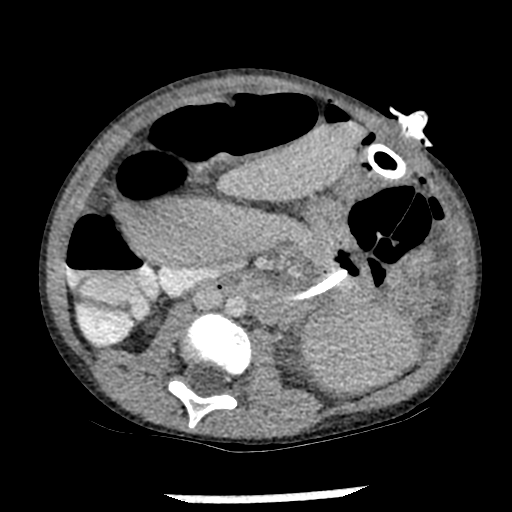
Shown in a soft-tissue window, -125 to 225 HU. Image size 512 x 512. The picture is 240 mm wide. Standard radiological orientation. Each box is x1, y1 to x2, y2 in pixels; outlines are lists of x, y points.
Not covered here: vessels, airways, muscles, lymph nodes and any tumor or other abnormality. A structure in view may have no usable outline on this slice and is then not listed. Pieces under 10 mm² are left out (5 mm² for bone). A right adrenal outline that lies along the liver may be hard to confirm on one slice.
Transverse CT slice, boy aged 5, IV contrast given.
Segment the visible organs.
Large bowel: outline [242, 90, 309, 93, 319, 106, 319, 121, 302, 137, 273, 150, 249, 157, 218, 160, 174, 191, 292, 216, 314, 235, 324, 260, 310, 261, 293, 244, 284, 242, 254, 255, 222, 263, 158, 267, 154, 271, 158, 286, 155, 301, 130, 333, 112, 345, 95, 347, 89, 344, 78, 328, 74, 302, 64, 276, 66, 245, 74, 222, 86, 211, 109, 213, 114, 171, 127, 155, 146, 145, 146, 128, 157, 115, 183, 104]; outline [344, 303, 382, 306, 402, 315, 417, 332, 419, 352, 405, 371, 383, 385, 358, 395, 337, 397, 323, 391, 311, 378, 302, 359, 300, 339, 316, 311, 324, 306]; area 91.2 cm²
Small bowel: outline [239, 261, 248, 261, 248, 263, 227, 273, 203, 281, 175, 297, 170, 297, 166, 293, 157, 275, 158, 270, 162, 268, 203, 268]; outline [413, 170, 419, 170, 426, 176, 445, 204, 453, 225, 458, 255, 457, 285, 449, 319, 427, 358, 417, 365, 421, 342, 415, 323, 403, 313, 379, 303, 327, 302, 312, 309, 291, 330, 276, 327, 273, 322, 280, 308, 280, 288, 287, 282, 309, 280, 315, 264, 326, 261, 321, 243, 301, 215, 303, 204, 315, 195, 341, 201, 357, 198, 401, 181]; x1=321 y1=104 x2=352 y2=124; area 46.9 cm²
Duodenum: outline [214, 283, 230, 284, 244, 288, 258, 289, 271, 292, 276, 296, 278, 300, 277, 311, 271, 319, 268, 321, 262, 321, 254, 315, 249, 304, 244, 298, 224, 293, 214, 288, 212, 285]; area 2.5 cm²
Liver: outline [346, 123, 359, 124, 365, 131, 357, 141, 356, 155, 351, 163, 336, 181, 326, 187, 302, 197, 270, 200, 231, 195, 216, 186, 218, 178, 230, 169, 269, 156, 320, 127]; area 14.3 cm²
Stomach: outline [375, 143, 384, 144, 398, 153, 407, 165, 406, 174, 401, 179, 388, 182, 358, 195, 348, 197, 335, 196, 331, 192, 331, 189, 348, 172, 360, 155]; area 5.3 cm²
Bone: outline [172, 381, 181, 382, 189, 390, 201, 398, 208, 398, 220, 395, 231, 396, 236, 401, 236, 405, 231, 409, 215, 408, 210, 410, 205, 413, 193, 427, 190, 427, 190, 415, 187, 407, 181, 399, 169, 389, 169, 384]; x1=188 y1=314 x2=250 y2=373
Body surface (skin): outline [233, 68, 284, 72, 382, 110, 392, 126, 408, 130, 426, 150, 436, 155, 464, 194, 475, 220, 482, 260, 475, 322, 451, 373, 429, 398, 407, 413, 362, 429, 298, 443, 234, 445, 175, 439, 141, 427, 107, 407, 75, 376, 56, 348, 42, 311, 38, 270, 46, 221, 68, 173, 104, 127, 136, 101, 189, 76]